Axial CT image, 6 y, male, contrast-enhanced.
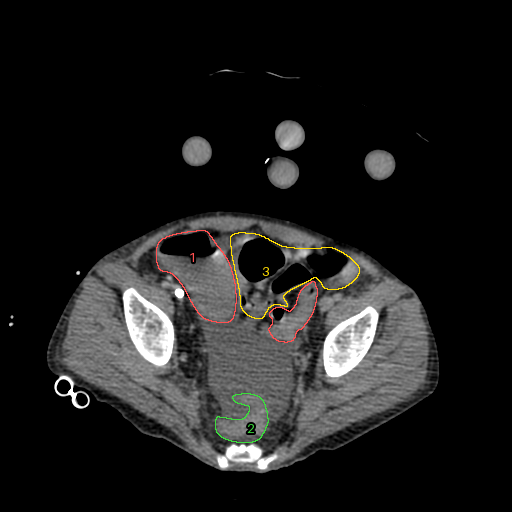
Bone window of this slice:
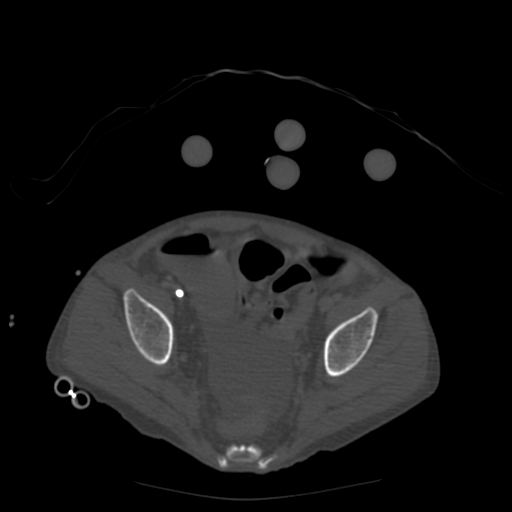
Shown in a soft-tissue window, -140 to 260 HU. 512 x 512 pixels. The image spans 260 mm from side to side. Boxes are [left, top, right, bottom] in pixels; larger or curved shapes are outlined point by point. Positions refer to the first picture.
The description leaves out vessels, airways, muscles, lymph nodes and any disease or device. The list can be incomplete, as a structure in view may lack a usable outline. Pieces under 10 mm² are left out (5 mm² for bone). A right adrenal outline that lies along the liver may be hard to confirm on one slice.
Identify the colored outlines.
1: large bowel
2: rectum
3: small bowel
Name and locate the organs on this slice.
- Large bowel: outline 196,230 209,233 231,267 236,303 233,318 228,322 203,318 179,281 171,273 158,268 158,242 172,234; outline 311,281 315,282 317,288 316,302 311,316 304,326 296,332 293,340 287,342 276,340 272,337 268,330 272,323 269,312 275,307 282,307 289,311 296,303 300,290
- Rectum: [215, 393, 268, 442]
- Small bowel: outline 238,232 259,234 287,247 335,248 358,265 359,273 351,283 338,289 324,288 314,277 283,296 287,306 274,304 262,318 251,317 240,306 231,255 230,236
- Bone: outline 129,288 133,288 144,299 159,308 171,322 174,337 172,352 163,365 156,365 147,360 138,351 130,336 123,299 124,292; outline 232,445 238,447 241,445 244,445 246,447 253,445 261,451 258,458 259,459 266,459 274,455 275,457 263,469 258,467 258,461 256,459 252,461 245,461 243,463 236,463 227,458 227,465 225,467 221,467 218,463 218,458 224,457 226,455 228,448; [323, 306, 377, 377]
- Body surface (skin): outline 216,211 254,213 301,224 365,252 401,279 419,298 435,339 438,377 432,391 403,413 349,443 266,472 227,471 212,467 178,447 140,431 109,406 74,394 52,371 48,362 48,346 64,307 85,274 106,254 151,230 187,216